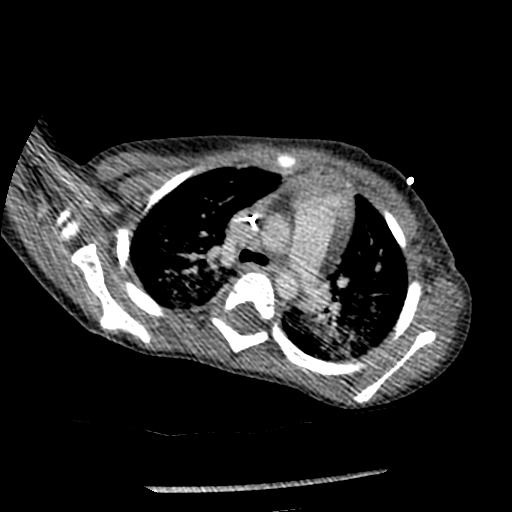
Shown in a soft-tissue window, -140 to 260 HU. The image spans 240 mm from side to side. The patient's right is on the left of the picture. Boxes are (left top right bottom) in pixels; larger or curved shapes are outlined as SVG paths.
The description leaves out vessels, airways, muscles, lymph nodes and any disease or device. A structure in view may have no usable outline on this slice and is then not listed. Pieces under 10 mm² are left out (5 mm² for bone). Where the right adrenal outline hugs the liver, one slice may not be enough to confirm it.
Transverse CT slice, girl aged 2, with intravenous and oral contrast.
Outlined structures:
[{"structure": "right lung", "location": ["outline M234 164L267 168L280 175L281 184L276 191L231 220L219 256L232 273L216 295L205 305L188 311L162 307L142 288L129 262L130 240L136 223L186 179L216 166Z"]},
{"structure": "spinal canal", "location": ["(229 303 259 334)"]},
{"structure": "esophagus", "location": ["(237 264 276 281)"]},
{"structure": "thymus", "location": ["outline M313 170H319L323 173V180L320 183L304 189L292 191L263 207H256V205L263 199L295 176Z"]},
{"structure": "left lung", "location": ["outline M357 195L367 198L380 212L400 246L409 274L407 290L393 329L378 346L358 356L344 353L322 359L294 344L282 329L281 318L285 311L297 308L317 324L327 326L334 323L339 307L332 298L327 275L348 237Z"]},
{"structure": "skeleton", "location": ["(58 210 69 223)", "(62 222 77 238)", "outline M90 244L95 245L96 255L102 270L103 283L109 295L132 319L144 328L149 337L148 342H145L139 336L127 329L119 327L108 329L102 326L100 321L104 315V310L101 300L88 285L83 271L71 260V257L78 250Z", "(115 230 129 267)", "outline M127 284H132L146 294L154 302L160 314L157 316L152 315L138 306L130 298L129 292L123 289V287L124 288Z", "outline M190 171L191 173L187 177L148 206L149 197L156 190H158L174 176Z", "outline M214 318H217L226 326H229L240 335H254L259 332H265L267 337L262 342L251 345L238 351H234L223 334L213 323Z", "(225 273 273 318)", "outline M274 325L294 346L304 354L325 362L345 366L351 364L357 368L346 373L323 374L293 363L288 359L280 345L274 338Z", "(278 156 294 166)", "outline M426 331H431L435 334V337L429 344L426 343L418 348L379 385L367 400L360 402L354 398L367 387L380 379L397 362L400 361L409 351L417 336L420 333Z", "(385 214 405 245)", "outline M412 284H416L420 287V294L418 297V302L416 304V310L408 326L397 336L396 333L400 315L404 307L408 293V288Z"]},
{"structure": "outer skin contour", "location": ["outline M41 129L48 131L70 156L77 159H86L131 141L210 134L319 138L360 148L408 178L451 250L471 298L470 324L460 351L441 374L415 392L370 409H346L274 383L192 361L140 353L97 335L72 317L1 240V209L12 178L26 144Z"]}]